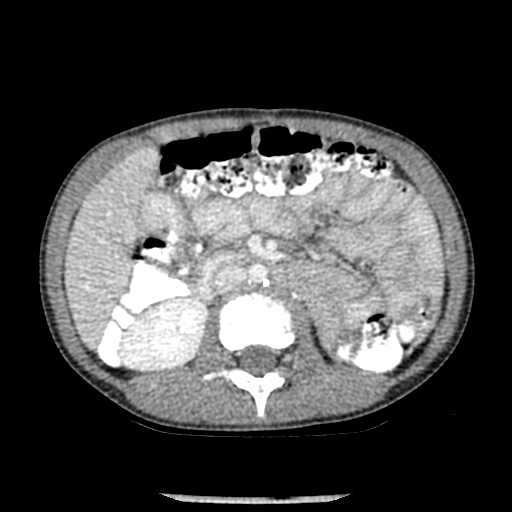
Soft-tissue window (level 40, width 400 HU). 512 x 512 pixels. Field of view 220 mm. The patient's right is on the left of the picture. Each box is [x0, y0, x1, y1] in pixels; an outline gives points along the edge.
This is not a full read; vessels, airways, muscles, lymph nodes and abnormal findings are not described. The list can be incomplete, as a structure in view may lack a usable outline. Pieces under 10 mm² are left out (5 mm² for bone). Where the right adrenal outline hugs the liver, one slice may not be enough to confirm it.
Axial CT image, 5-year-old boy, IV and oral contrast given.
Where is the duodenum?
Outline 220,248 231,252 246,250 262,259 264,263 244,262 219,269 212,278 212,286 217,298 210,303 206,303 199,297 196,291 194,285 194,272 203,258.
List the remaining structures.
Spinal canal: [239, 343, 275, 375]
Liver: outline 141,147 153,151 138,205 137,230 128,258 127,281 95,348 90,349 80,337 66,294 65,262 70,231 82,203 96,183 119,160
Small intestine: outline 152,158 155,160 158,187 177,196 185,207 211,196 236,200 250,192 274,199 304,196 316,191 330,176 345,175 352,168 373,181 398,176 423,196 437,223 444,256 442,295 439,299 408,303 395,312 370,311 337,337 327,351 307,304 278,285 272,278 271,268 285,260 315,260 368,276 370,271 365,266 348,261 317,239 316,234 326,230 330,223 323,217 314,217 310,240 280,239 255,232 246,236 245,247 218,246 206,253 198,241 177,227 139,238 141,203
Large intestine: outline 169,230 196,242 201,248 201,254 194,262 187,281 191,293 167,297 140,310 126,325 119,339 119,365 111,366 99,357 98,349 116,304 130,288 134,250 145,237 164,234; outline 264,124 285,125 329,138 370,144 392,157 393,171 385,178 371,179 352,164 343,173 328,174 320,185 302,195 272,197 248,191 237,197 226,197 214,193 190,206 184,205 176,194 159,184 159,144 176,138; outline 425,301 440,304 439,319 430,334 416,348 407,350 394,368 387,371 369,371 346,365 334,356 335,343 371,313 381,311 398,316 407,308
Right kidney: outline 176,298 197,300 206,309 203,333 194,356 184,363 162,369 135,370 125,366 120,358 120,345 132,322 150,306
Bones: outline 252,292 268,298 271,301 266,302 268,307 282,306 283,312 290,316 289,328 286,328 285,325 283,327 284,332 292,334 294,338 287,346 273,348 259,343 229,350 220,340 220,312 222,308 239,295 243,296; outline 235,371 244,371 256,378 262,378 267,373 272,372 276,373 283,379 283,383 280,386 274,388 268,394 263,409 263,415 258,415 256,401 254,397 247,390 238,387 229,377 226,377
Skin surface: outline 220,108 309,109 371,122 417,144 448,180 463,211 471,239 474,261 471,308 462,335 448,358 427,380 404,397 363,417 307,428 279,431 179,429 152,423 124,410 84,380 59,351 42,306 38,262 44,224 66,175 87,151 118,132 173,115